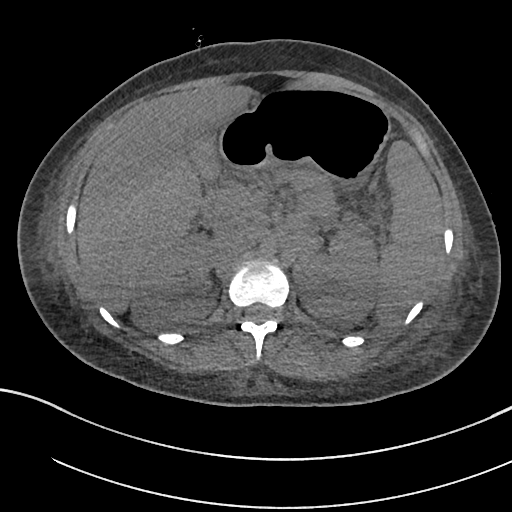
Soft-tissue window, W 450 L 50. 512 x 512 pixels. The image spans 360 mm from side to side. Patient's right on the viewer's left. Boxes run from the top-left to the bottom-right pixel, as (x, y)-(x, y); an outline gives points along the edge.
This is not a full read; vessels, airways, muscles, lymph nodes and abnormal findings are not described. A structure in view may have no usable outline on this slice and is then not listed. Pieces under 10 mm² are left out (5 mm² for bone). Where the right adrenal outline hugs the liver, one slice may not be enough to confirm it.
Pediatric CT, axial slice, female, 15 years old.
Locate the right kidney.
Outline (195, 233) (206, 234) (212, 243) (210, 270) (218, 289) (213, 312) (201, 327) (192, 331) (150, 333) (139, 328) (130, 311) (138, 278) (160, 253).
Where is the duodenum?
Outline (225, 173) (231, 173) (235, 175) (236, 180) (232, 184) (218, 187) (213, 192) (212, 200) (219, 219) (219, 224) (215, 228) (204, 227) (201, 224) (199, 218) (199, 206) (201, 196) (205, 191) (215, 187).
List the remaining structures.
Liver: outline (236, 85) (247, 86) (251, 90) (245, 108) (215, 130) (190, 127) (185, 132) (185, 152) (201, 188) (193, 228) (163, 248) (144, 266) (135, 279) (127, 307) (122, 312) (108, 310) (84, 272) (77, 240) (82, 192) (104, 141) (127, 113) (150, 100) (180, 90); (288, 80)-(336, 88)
Gallbladder: (186, 129)-(221, 188)
Pancreas: (214, 186)-(266, 222)
Stomach: outline (285, 89) (350, 92) (375, 102) (387, 112) (390, 119) (387, 142) (362, 191) (352, 195) (343, 193) (330, 177) (313, 167) (240, 170) (226, 163) (220, 152) (223, 129) (236, 115) (253, 108) (264, 95)
Spinal canal: (245, 303)-(272, 323)
Small intestine: outline (282, 170) (312, 171) (329, 179) (334, 184) (341, 202) (341, 209) (321, 234) (311, 230) (289, 231) (284, 227) (284, 224) (295, 210) (295, 199) (292, 187) (288, 183) (278, 183) (276, 180) (276, 175)
Left kidney: outline (341, 232) (357, 232) (370, 238) (375, 245) (378, 262) (377, 290) (371, 311) (351, 329) (332, 327) (309, 314) (300, 302) (293, 278) (298, 256) (326, 251) (332, 239)
Spleen: outline (398, 141) (407, 141) (414, 146) (437, 188) (443, 216) (444, 263) (432, 292) (420, 299) (399, 324) (383, 326) (377, 322) (381, 264) (393, 225) (393, 201) (386, 166) (390, 147)
Bones: (66, 206)-(75, 232); (100, 308)-(117, 326); (159, 334)-(182, 343); (229, 262)-(288, 307); outline (269, 320) (274, 321) (276, 323) (276, 328) (273, 331) (269, 331) (266, 333) (263, 337) (260, 354) (258, 356) (256, 354) (256, 341) (253, 335) (249, 331) (244, 331) (241, 326) (245, 321) (250, 321) (256, 325) (261, 325); (343, 337)-(363, 346); (406, 302)-(422, 323); (444, 230)-(452, 252)
Skin surface: outline (277, 38) (317, 42) (347, 50) (378, 64) (404, 82) (449, 133) (487, 203) (501, 258) (501, 283) (495, 311) (475, 348) (446, 375) (420, 389) (373, 403) (334, 407) (222, 407) (186, 401) (141, 389) (83, 363) (52, 334) (30, 300) (18, 259) (18, 220) (30, 181) (58, 139) (117, 86) (153, 64) (199, 47)